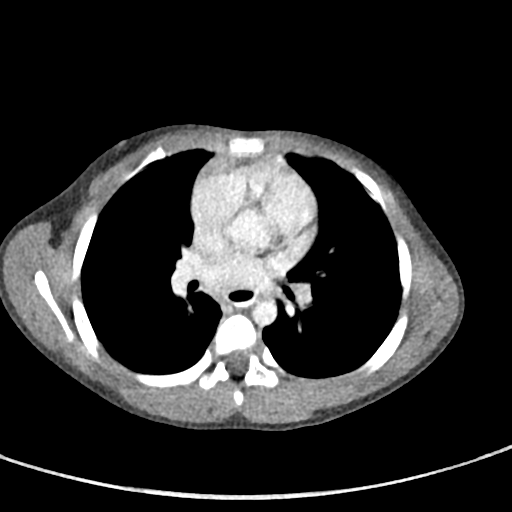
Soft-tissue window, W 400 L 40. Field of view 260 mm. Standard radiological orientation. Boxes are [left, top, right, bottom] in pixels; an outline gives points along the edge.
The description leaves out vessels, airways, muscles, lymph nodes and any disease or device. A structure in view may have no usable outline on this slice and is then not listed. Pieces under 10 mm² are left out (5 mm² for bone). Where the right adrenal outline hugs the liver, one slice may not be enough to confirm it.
Axial CT, 4-year-old boy, with contrast.
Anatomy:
- Vertebral canal: [226, 352, 249, 375]
- Right lung: outline 194,150 208,156 195,174 189,190 187,211 191,239 188,243 179,242 179,255 173,263 169,286 174,298 184,302 188,317 194,313 188,298 191,294 208,296 221,313 211,338 194,363 179,371 147,373 117,359 96,334 84,304 82,268 98,219 118,191 148,168
- Left lung: outline 292,157 321,160 351,177 376,204 395,245 399,278 399,304 395,318 383,340 362,363 335,375 307,377 293,373 276,360 264,340 264,331 277,323 281,310 288,320 295,319 295,332 301,337 304,334 302,315 314,305 312,283 317,278 331,276 323,267 318,267 312,276 297,275 314,257 324,227 318,196 290,162 with a hole 332,245 336,246 336,252 327,256 324,252
- Heart: outline 264,159 272,159 287,167 306,184 316,206 315,229 301,256 275,279 256,286 228,286 206,263 196,245 192,214 194,187 203,174
- Thymus: outline 217,153 236,157 239,161 236,165 231,167 214,169 200,173 199,172 202,167
- Esophagus: [224, 287, 257, 308]
- Bone: outline 38,271 41,271 46,277 50,293 73,335 71,340 68,339 57,316 39,292 35,284 35,275; outline 93,215 95,216 95,222 89,242 81,262 79,272 77,276 73,279 73,258 75,248 84,224; outline 76,299 82,305 95,336 97,343 96,357 88,352 76,326 73,309 73,302; outline 158,148 161,148 165,154 162,157 154,159 138,168 144,160; outline 207,350 209,351 211,356 209,364 195,379 189,383 160,387 148,385 138,378 138,376 165,376 183,372 199,362; outline 219,362 223,363 224,368 228,374 228,377 225,380 219,379 213,386 207,389 203,388 199,383 200,379 204,376 210,376; [215, 314, 256, 353]; [230, 138, 262, 155]; [234, 391, 243, 404]; [245, 355, 277, 386]; [262, 348, 277, 366]; outline 354,170 357,170 367,175 376,184 381,193 385,208 378,200 372,196 373,194 357,177 356,172; outline 404,316 406,318 405,328 394,352 378,368 371,371 370,368 365,365 384,342 397,322; [398, 239, 411, 294]
- Body surface (skin): outline 179,122 302,130 349,143 377,159 409,196 445,249 461,282 464,299 461,320 440,354 411,380 360,409 324,423 285,431 202,430 151,421 108,402 46,358 1,309 1,236 62,191 115,143 150,128